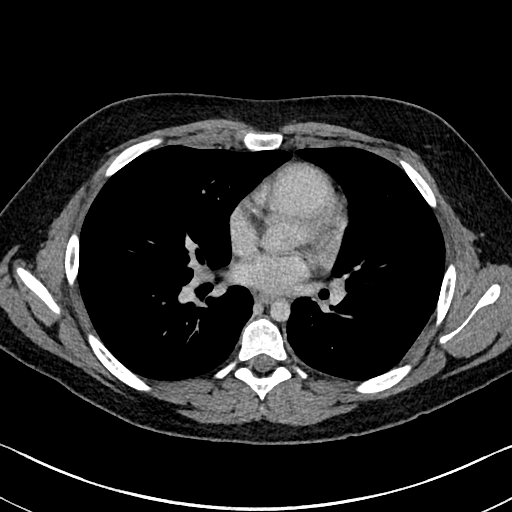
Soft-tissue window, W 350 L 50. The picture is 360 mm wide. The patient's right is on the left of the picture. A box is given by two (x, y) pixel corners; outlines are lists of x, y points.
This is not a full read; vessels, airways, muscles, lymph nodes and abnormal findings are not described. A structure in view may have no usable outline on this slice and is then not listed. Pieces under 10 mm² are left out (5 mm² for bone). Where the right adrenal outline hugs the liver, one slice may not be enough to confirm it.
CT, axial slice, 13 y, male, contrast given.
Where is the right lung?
Outline (166, 146) (273, 152) (273, 169) (238, 201) (229, 214) (227, 264) (214, 268) (204, 257) (199, 260) (197, 251) (200, 246) (185, 232) (183, 247) (189, 259) (185, 266) (193, 274) (180, 287) (177, 301) (180, 304) (190, 302) (197, 309) (207, 308) (207, 298) (219, 298) (229, 288) (240, 286) (249, 293) (253, 302) (251, 314) (228, 355) (203, 373) (179, 379) (142, 375) (127, 367) (108, 348) (86, 308) (78, 277) (82, 226) (104, 185) (139, 156) with a hole (198, 317) (200, 333) (196, 332) (186, 343); (196, 284)-(211, 298).
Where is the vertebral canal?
At (254, 354)-(272, 372).
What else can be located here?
- Left lung: outline (306, 148) (354, 148) (390, 162) (417, 189) (433, 213) (443, 239) (443, 273) (433, 310) (401, 358) (382, 373) (365, 379) (341, 377) (309, 365) (288, 340) (292, 305) (299, 298) (308, 298) (324, 314) (356, 319) (350, 313) (332, 308) (348, 294) (346, 282) (353, 281) (350, 277) (362, 268) (366, 260) (364, 258) (340, 274) (333, 272) (352, 229) (350, 202) (341, 183) (326, 168) (298, 153)
- Heart: outline (293, 160) (307, 162) (327, 173) (339, 186) (347, 203) (348, 221) (330, 272) (315, 292) (294, 297) (230, 283) (228, 268) (233, 253) (230, 221) (234, 211) (268, 175)
- Esophagus: (259, 292)-(274, 305)
- Bone: outline (19, 268) (23, 269) (30, 274) (46, 289) (58, 307) (58, 312) (52, 310) (34, 291) (26, 285) (17, 271); (65, 235)-(78, 282); outline (90, 336) (95, 338) (114, 358) (148, 388) (138, 389) (127, 384) (114, 375) (101, 362) (94, 352) (90, 343); outline (150, 140) (159, 141) (135, 156) (111, 174) (108, 175) (106, 173) (113, 161) (121, 153) (132, 146); (217, 364)-(233, 377); outline (279, 367) (286, 369) (290, 373) (290, 376) (287, 379) (280, 381) (271, 389) (268, 390) (263, 398) (261, 398) (257, 392) (245, 381) (238, 378) (235, 375) (235, 373) (239, 369) (246, 368) (255, 378) (268, 378) (271, 377) (276, 369); (239, 319)-(285, 360); (244, 133)-(281, 149); outline (405, 366) (409, 367) (406, 374) (388, 388) (376, 392) (362, 392) (358, 390) (358, 388) (368, 380); outline (402, 162) (405, 162) (416, 171) (427, 184) (435, 199) (434, 205) (431, 205) (423, 196) (406, 172) (401, 163); outline (450, 266) (452, 266) (455, 271) (454, 290) (447, 311) (438, 323) (438, 301) (440, 291) (444, 276); outline (468, 318) (467, 322) (449, 339) (444, 342) (440, 341) (440, 339) (443, 336) (456, 330); outline (494, 284) (499, 286) (499, 294) (496, 299) (493, 302) (478, 308) (470, 316) (479, 300)
- Body surface (skin): outline (163, 92) (255, 100) (334, 94) (381, 96) (415, 104) (447, 122) (511, 196) (511, 372) (438, 409) (393, 427) (332, 441) (256, 445) (177, 437) (139, 427) (91, 404) (1, 351) (1, 208) (49, 152) (85, 118) (126, 98)